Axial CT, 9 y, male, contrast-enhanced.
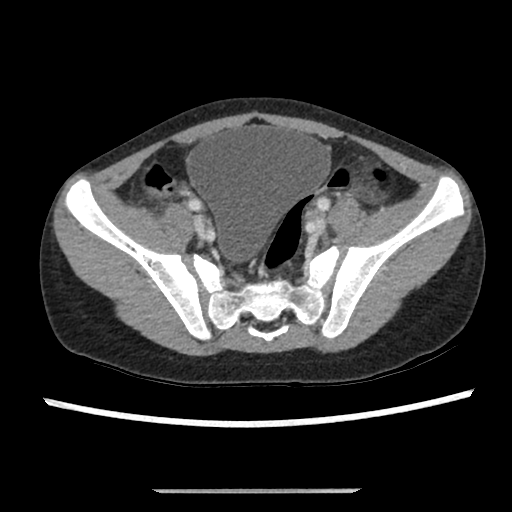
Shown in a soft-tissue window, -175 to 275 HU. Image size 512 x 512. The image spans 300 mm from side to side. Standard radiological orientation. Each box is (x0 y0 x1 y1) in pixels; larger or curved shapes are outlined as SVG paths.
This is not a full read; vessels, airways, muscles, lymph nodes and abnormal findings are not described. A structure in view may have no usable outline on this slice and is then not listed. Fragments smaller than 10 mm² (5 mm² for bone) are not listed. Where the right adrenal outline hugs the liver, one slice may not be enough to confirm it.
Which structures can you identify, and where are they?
Large intestine: (140 160 178 199); outline M339 166H344L349 170L351 174L350 185L347 187L325 189L318 194L303 214L301 243L296 255L287 263L272 271H263L260 268L262 257L282 217L297 201L319 189Z; (370 165 387 182). The urinary bladder is at outline M248 125L276 126L306 134L329 148L331 161L321 184L288 207L255 255L243 263L234 264L220 251L214 217L190 182L186 157L204 139Z. Bones: outline M80 180L89 184L93 198L104 215L130 239L153 252L176 254L180 257L196 281L208 337H197L187 329L173 306L135 258L89 230L74 216L66 204V196L71 187Z; outline M332 247L337 249L338 257L333 272L320 288L323 308L313 322L301 321L291 307L284 308L271 319H260L250 311H242L233 324L226 328L218 327L208 314L211 293L195 269L194 256H199L218 269L222 292L237 295L248 286L276 282H283L294 289L305 286L310 276V262Z; (249 326 287 339); outline M443 177H448L456 183L463 203V212L413 237L395 250L370 280L346 326L337 335L326 336L322 328L330 312L336 274L348 250L351 247L375 246L401 231L427 205Z. The skin surface is at outline M252 96L300 100L339 112L434 154L460 174L471 191L481 218L485 265L473 311L452 340L428 355L356 383L243 387H191L143 379L78 355L58 340L42 298L39 253L46 217L64 182L86 163L172 116L208 102Z.